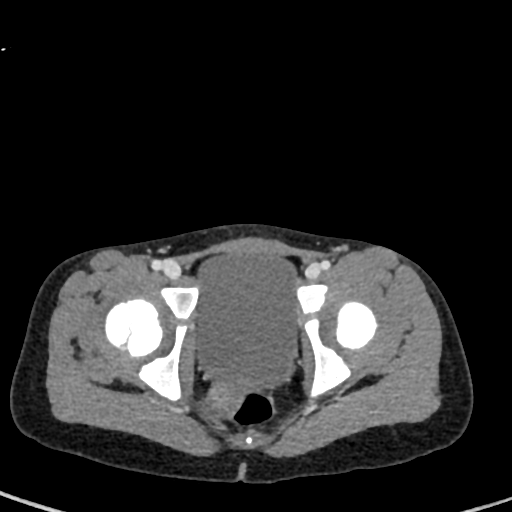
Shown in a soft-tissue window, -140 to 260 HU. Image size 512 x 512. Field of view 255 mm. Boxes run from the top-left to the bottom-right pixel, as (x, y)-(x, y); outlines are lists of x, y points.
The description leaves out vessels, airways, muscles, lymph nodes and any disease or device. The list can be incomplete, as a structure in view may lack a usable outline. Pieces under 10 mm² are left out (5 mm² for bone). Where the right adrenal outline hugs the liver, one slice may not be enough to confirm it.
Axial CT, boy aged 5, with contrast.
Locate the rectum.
At (207, 381)-(275, 427); about 6.0 cm² on this slice.
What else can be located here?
Urinary bladder: outline (230, 254) (279, 256) (291, 265) (296, 275) (296, 350) (289, 377) (272, 387) (222, 379) (207, 371) (198, 358) (202, 294) (198, 274) (208, 260); about 29.7 cm² on this slice
Right femoral head: outline (135, 299) (143, 300) (155, 309) (156, 319) (161, 329) (161, 338) (157, 346) (152, 351) (140, 356) (132, 355) (127, 349) (120, 349) (112, 344) (105, 331) (108, 312) (118, 304); about 6.2 cm² on this slice
Left femoral head: (336, 301)-(376, 348); about 3.7 cm² on this slice
Other bones: outline (184, 325) (186, 330) (181, 343) (177, 363) (180, 396) (177, 399) (172, 400) (160, 394) (147, 384) (140, 378) (139, 373) (144, 365) (156, 358) (163, 358) (171, 352) (175, 343) (176, 328); (161, 287)-(198, 318); (297, 285)-(327, 313); outline (312, 319) (316, 319) (318, 321) (318, 336) (322, 345) (333, 350) (342, 359) (350, 371) (350, 374) (341, 382) (314, 396) (311, 394) (311, 392) (314, 382) (315, 357) (312, 344) (305, 328) (305, 324)
Outer skin contour: outline (227, 224) (267, 224) (370, 242) (398, 252) (422, 268) (449, 307) (469, 367) (473, 401) (469, 421) (461, 435) (448, 446) (404, 464) (271, 485) (213, 485) (125, 473) (51, 451) (25, 435) (12, 416) (10, 388) (32, 305) (49, 273) (64, 260) (87, 250)